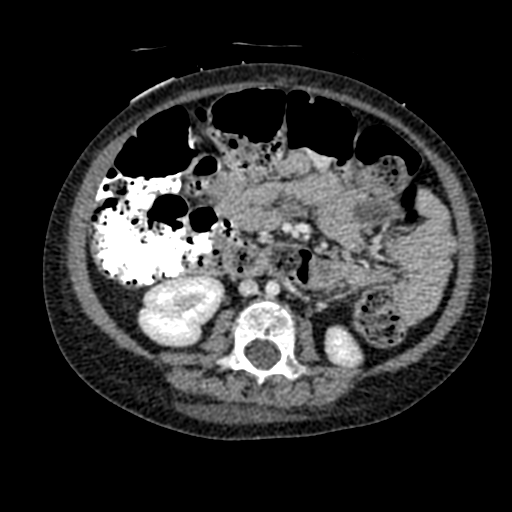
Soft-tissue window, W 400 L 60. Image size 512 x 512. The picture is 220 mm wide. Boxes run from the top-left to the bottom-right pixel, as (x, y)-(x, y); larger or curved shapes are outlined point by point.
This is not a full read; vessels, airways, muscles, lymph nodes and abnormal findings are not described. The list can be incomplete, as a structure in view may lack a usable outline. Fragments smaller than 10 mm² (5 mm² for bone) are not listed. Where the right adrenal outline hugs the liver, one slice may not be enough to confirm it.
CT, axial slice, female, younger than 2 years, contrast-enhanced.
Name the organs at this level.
Small intestine, large intestine, right kidney and left kidney.
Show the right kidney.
Outline (187, 276) (219, 280) (223, 285) (221, 303) (212, 317) (199, 326) (202, 333) (195, 344) (174, 347) (161, 345) (146, 335) (138, 322) (140, 310) (144, 306) (144, 295) (158, 284).
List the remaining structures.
Small intestine: outline (223, 172) (240, 172) (253, 183) (282, 182) (315, 173) (334, 173) (346, 188) (365, 196) (394, 198) (396, 207) (390, 219) (364, 225) (358, 230) (365, 243) (359, 251) (353, 251) (324, 234) (318, 226) (316, 209) (285, 191) (279, 192) (270, 205) (280, 216) (279, 225) (270, 230) (247, 231) (234, 213) (209, 195) (217, 177); outline (424, 187) (446, 206) (451, 228) (451, 268) (439, 304) (429, 316) (410, 325) (394, 302) (392, 279) (358, 286) (338, 279) (323, 289) (318, 288) (318, 258) (403, 275) (405, 266) (392, 244) (398, 238) (417, 231) (429, 219) (419, 205)
Large intestine: outline (254, 84) (313, 90) (349, 103) (359, 115) (362, 125) (385, 121) (398, 129) (418, 148) (424, 159) (414, 179) (419, 184) (417, 207) (425, 221) (410, 232) (397, 232) (393, 224) (398, 209) (396, 197) (369, 194) (349, 187) (341, 181) (337, 171) (319, 170) (296, 178) (253, 181) (241, 170) (226, 169) (215, 177) (207, 197) (237, 219) (257, 247) (293, 243) (311, 249) (317, 262) (316, 286) (312, 291) (300, 289) (286, 274) (275, 272) (243, 277) (228, 273) (176, 272) (137, 289) (126, 289) (111, 280) (100, 270) (92, 254) (87, 215) (98, 184) (121, 141) (135, 125) (158, 110) (188, 101) (208, 107) (220, 93); outline (383, 283) (392, 285) (391, 301) (407, 326) (403, 340) (396, 345) (386, 348) (367, 343) (352, 322) (352, 311) (358, 296) (366, 289)
Left kidney: (323, 326)-(365, 368)
Bones: outline (260, 302) (279, 306) (280, 309) (288, 313) (293, 322) (293, 358) (288, 355) (285, 362) (291, 372) (297, 374) (293, 378) (283, 374) (270, 374) (259, 382) (259, 378) (255, 374) (243, 368) (234, 369) (220, 361) (229, 358) (234, 352) (235, 331) (239, 325) (238, 320) (241, 314) (253, 304) with a hole (256, 337) (273, 341) (281, 352) (280, 360) (267, 371) (256, 369) (243, 354) (243, 347)
Skin surface: outline (245, 62) (298, 64) (342, 74) (380, 90) (412, 111) (439, 135) (462, 164) (478, 195) (491, 247) (490, 292) (479, 335) (462, 363) (441, 384) (414, 405) (382, 421) (318, 435) (277, 439) (217, 440) (181, 433) (142, 419) (97, 393) (67, 362) (52, 332) (43, 292) (44, 241) (58, 193) (81, 153) (108, 122) (149, 88) (185, 74)